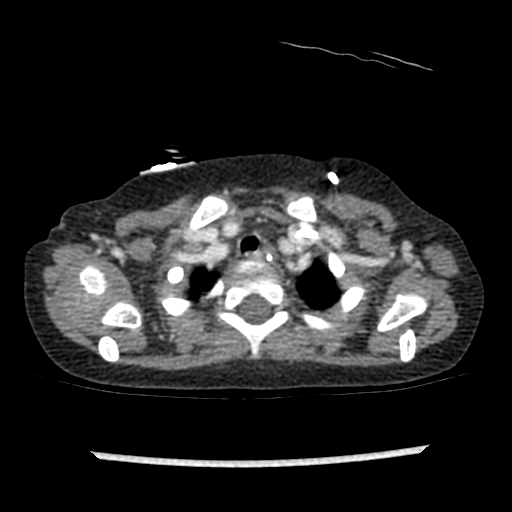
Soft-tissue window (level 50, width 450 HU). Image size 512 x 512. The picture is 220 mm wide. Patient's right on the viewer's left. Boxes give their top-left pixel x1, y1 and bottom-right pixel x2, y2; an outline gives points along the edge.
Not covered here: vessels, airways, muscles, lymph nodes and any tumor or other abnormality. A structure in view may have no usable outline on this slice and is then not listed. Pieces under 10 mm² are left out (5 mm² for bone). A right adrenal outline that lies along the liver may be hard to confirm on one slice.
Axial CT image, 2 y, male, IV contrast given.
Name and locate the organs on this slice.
Right lung: x1=191 y1=269 x2=213 y2=291. The vertebral canal is at x1=241 y1=295 x2=268 y2=322. Esophagus: x1=259 y1=246 x2=278 y2=264. The left lung is at x1=311 y1=275 x2=336 y2=307. The bone is at x1=80 y1=266 x2=105 y2=294; x1=98 y1=336 x2=118 y2=361; x1=102 y1=302 x2=140 y2=328; x1=162 y1=296 x2=189 y2=315; x1=167 y1=266 x2=183 y2=283; outline [209, 196, 223, 200, 227, 205, 226, 211, 215, 219, 198, 228, 197, 230, 189, 230, 190, 222, 193, 215, 202, 203, 202, 201]; x1=210 y1=281 x2=223 y2=295; outline [279, 311, 286, 312, 287, 319, 265, 335, 259, 341, 257, 351, 255, 353, 252, 350, 251, 342, 238, 329, 226, 322, 219, 315, 221, 313, 232, 313, 240, 317, 250, 325, 260, 325, 272, 318]; outline [260, 279, 270, 279, 281, 288, 282, 299, 279, 303, 274, 304, 258, 292, 251, 291, 245, 295, 232, 308, 228, 309, 226, 307, 225, 300, 227, 292, 232, 287, 243, 287, 249, 282, 255, 282]; x1=240 y1=261 x2=262 y2=271; x1=287 y1=197 x2=316 y2=222; x1=304 y1=315 x2=330 y2=329; x1=328 y1=253 x2=344 y2=277; x1=341 y1=286 x2=363 y2=312; outline [399, 294, 404, 296, 419, 296, 424, 300, 426, 304, 424, 310, 421, 313, 411, 317, 391, 329, 380, 331, 378, 329, 378, 325, 386, 312, 396, 301, 396, 297]; x1=399 y1=329 x2=416 y2=361. Body surface (skin) at outline [260, 153, 314, 158, 349, 157, 364, 161, 383, 172, 411, 199, 457, 233, 477, 270, 483, 294, 477, 328, 462, 357, 446, 371, 408, 383, 271, 391, 116, 387, 80, 379, 57, 366, 40, 345, 25, 307, 24, 266, 35, 244, 74, 206, 110, 193, 153, 166, 177, 159, 201, 160].